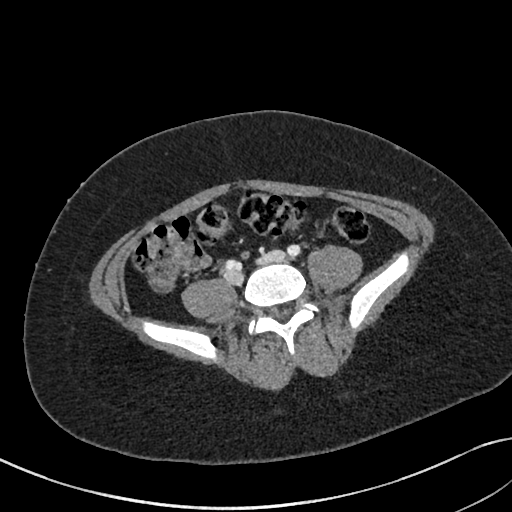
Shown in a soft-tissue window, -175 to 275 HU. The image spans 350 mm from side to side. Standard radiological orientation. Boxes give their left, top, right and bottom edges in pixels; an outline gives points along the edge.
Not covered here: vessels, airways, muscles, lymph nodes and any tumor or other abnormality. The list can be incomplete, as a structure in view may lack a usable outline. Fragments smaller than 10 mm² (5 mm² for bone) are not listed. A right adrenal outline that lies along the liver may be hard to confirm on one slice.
Transverse CT slice, 10-year-old female, contrast given.
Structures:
- Large intestine: outline (160, 223) (164, 224) (166, 227) (168, 262) (177, 274) (175, 287) (169, 293) (164, 294) (156, 292) (132, 262) (132, 253) (137, 243) (151, 228); outline (210, 202) (217, 202) (227, 207) (232, 219) (231, 224) (225, 235) (217, 243) (211, 246) (206, 246) (200, 242) (196, 235) (195, 220) (196, 216) (202, 208); outline (249, 190) (268, 191) (293, 200) (305, 200) (309, 208) (303, 225) (298, 230) (280, 237) (266, 237) (254, 232) (237, 217) (240, 198) (245, 191); outline (342, 204) (357, 208) (365, 214) (370, 224) (370, 234) (366, 242) (360, 244) (352, 243) (341, 236) (334, 228) (331, 220) (331, 215) (334, 209)
- Small intestine: outline (184, 214) (186, 214) (190, 219) (192, 230) (197, 242) (213, 259) (213, 261) (211, 265) (205, 269) (180, 273) (176, 270) (170, 259) (171, 243) (169, 239) (168, 223) (170, 220); left=240, top=250, right=249, bottom=259
- Bones: outline (145, 322) (168, 328) (196, 332) (207, 336) (210, 343) (215, 349) (215, 357) (211, 358) (199, 355) (173, 343) (154, 339) (144, 330); outline (276, 264) (289, 266) (297, 271) (306, 285) (302, 292) (293, 299) (271, 305) (256, 305) (247, 300) (245, 291) (248, 280) (252, 274) (263, 267); outline (304, 304) (311, 304) (315, 306) (317, 310) (313, 309) (311, 311) (313, 316) (310, 319) (301, 323) (293, 333) (293, 353) (291, 353) (288, 349) (288, 346) (284, 338) (275, 331) (266, 330) (262, 332) (257, 332) (254, 328) (251, 332) (249, 331) (250, 322) (252, 320) (256, 322) (261, 317) (270, 317) (280, 324) (286, 324) (297, 312) (301, 309) (307, 308); outline (403, 254) (407, 257) (406, 270) (380, 293) (370, 306) (363, 319) (356, 327) (353, 327) (350, 322) (350, 314) (354, 296) (368, 282) (378, 276)
- Skin surface: outline (260, 110) (306, 114) (375, 134) (440, 170) (481, 207) (511, 244) (510, 378) (470, 401) (355, 447) (280, 461) (214, 466) (181, 461) (140, 461) (79, 441) (56, 424) (39, 404) (30, 385) (24, 357) (24, 316) (30, 282) (56, 219) (73, 193) (97, 168) (135, 142) (190, 122)